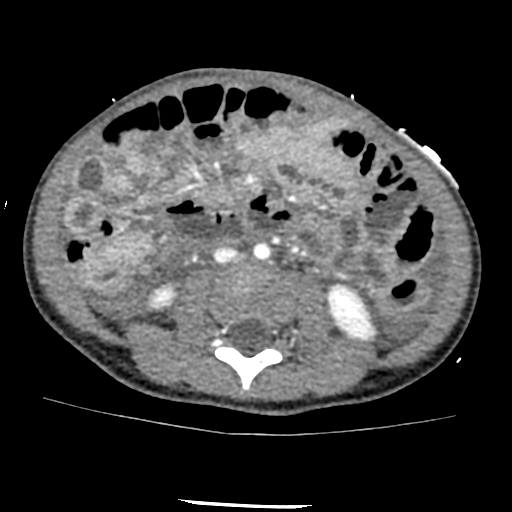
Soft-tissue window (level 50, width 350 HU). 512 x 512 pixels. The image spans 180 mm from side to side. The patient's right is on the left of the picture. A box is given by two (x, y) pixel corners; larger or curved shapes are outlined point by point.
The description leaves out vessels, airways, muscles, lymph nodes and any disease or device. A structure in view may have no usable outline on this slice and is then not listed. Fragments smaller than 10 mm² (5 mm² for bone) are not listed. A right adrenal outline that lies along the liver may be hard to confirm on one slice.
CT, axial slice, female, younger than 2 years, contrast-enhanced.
Structures:
[{"structure": "large intestine", "location": ["outline (102, 217) (131, 222) (147, 231) (154, 241) (153, 254) (138, 265) (123, 289) (113, 297) (74, 283) (68, 276) (62, 255) (63, 245) (69, 238) (91, 231)", "outline (412, 274) (421, 276) (430, 284) (432, 294) (428, 302) (422, 307) (405, 310) (392, 315) (384, 315) (381, 313) (375, 303) (378, 290) (383, 286) (392, 284) (401, 278)"]},
{"structure": "small intestine", "location": ["outline (207, 82) (272, 86) (343, 114) (397, 151) (418, 175) (439, 221) (439, 242) (428, 267) (381, 284) (371, 297) (367, 297) (354, 284) (336, 278) (297, 245) (275, 232) (248, 247) (221, 244) (189, 255) (161, 275) (153, 264) (158, 245) (156, 233) (139, 221) (103, 214) (90, 229) (70, 231) (63, 220) (64, 199) (72, 169) (86, 142) (108, 121) (136, 104)"]},
{"structure": "right kidney", "location": ["outline (172, 280) (177, 280) (180, 285) (180, 291) (174, 304) (171, 308) (166, 311) (149, 311) (146, 308) (145, 304) (146, 299) (151, 290)"]},
{"structure": "left kidney", "location": ["outline (333, 284) (345, 284) (352, 287) (359, 294) (367, 308) (377, 333) (373, 342) (367, 343) (354, 339) (347, 339) (340, 332) (327, 305) (327, 290)"]},
{"structure": "bones", "location": ["outline (219, 347) (231, 347) (247, 358) (253, 357) (265, 349) (273, 349) (279, 352) (282, 358) (280, 361) (269, 364) (261, 369) (252, 378) (248, 388) (245, 389) (237, 371) (227, 362) (216, 357) (215, 351)"]},
{"structure": "skin surface", "location": ["outline (202, 70) (289, 74) (329, 86) (415, 138) (445, 165) (475, 226) (481, 274) (469, 322) (453, 350) (434, 369) (389, 395) (365, 403) (292, 416) (249, 415) (169, 401) (137, 391) (94, 364) (44, 320) (26, 282) (23, 233) (30, 201) (48, 163) (76, 131) (128, 96) (165, 78)"]}]